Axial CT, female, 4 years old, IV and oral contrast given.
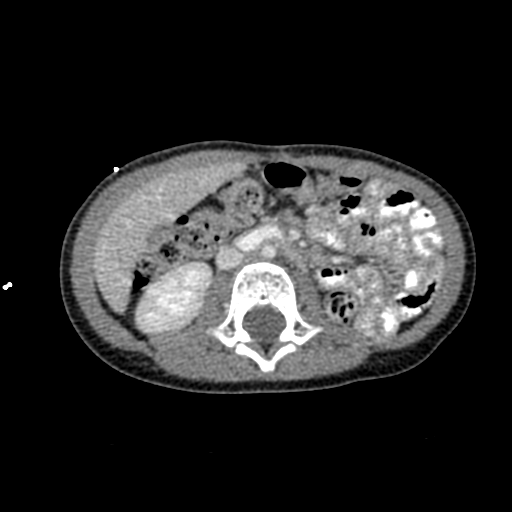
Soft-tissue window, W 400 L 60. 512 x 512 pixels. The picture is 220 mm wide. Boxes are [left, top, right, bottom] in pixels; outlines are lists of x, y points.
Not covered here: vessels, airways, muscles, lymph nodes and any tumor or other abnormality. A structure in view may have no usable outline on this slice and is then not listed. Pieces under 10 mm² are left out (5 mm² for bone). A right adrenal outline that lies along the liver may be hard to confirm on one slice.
Outlined structures:
The liver is at outline 228,163 242,163 244,166 180,216 157,221 151,226 133,272 125,311 120,315 113,310 104,300 94,275 96,240 106,219 130,194 155,178 175,171. Gallbladder: [146, 223, 170, 242]. The duodenum is at outline 268,220 274,220 282,226 286,235 307,265 305,269 295,264 275,243 266,242 251,255 244,255 236,249 232,243 232,240 238,234. Small bowel: outline 373,178 398,184 419,196 433,212 445,243 444,272 433,301 424,310 401,321 395,334 384,339 371,339 354,329 360,312 360,295 354,289 335,286 319,291 312,275 318,265 358,265 366,259 322,245 285,223 279,212 288,206 294,215 302,217 305,208 359,192. Large bowel at outline 274,162 295,162 310,174 347,172 363,175 367,180 352,191 306,205 286,196 272,201 260,210 251,225 231,234 209,258 188,259 156,275 138,289 135,276 149,245 166,236 176,220 234,179 252,175 262,165; [323, 289, 358, 324]. The right kidney is at outline 193,261 205,262 212,274 199,314 188,324 171,331 155,334 141,331 135,324 135,313 145,289 162,274. Bone at outline 258,262 267,262 283,269 293,286 296,309 300,317 308,325 320,329 301,344 291,340 281,341 280,335 286,327 286,318 274,305 270,302 256,303 248,309 241,323 250,338 243,343 247,347 267,361 271,360 280,348 288,344 295,347 293,351 279,358 273,369 268,371 263,371 251,357 237,353 234,344 227,346 214,334 228,315 236,276 244,266. Body surface (skin): outline 208,140 266,145 332,144 360,148 400,161 432,178 457,202 473,239 475,280 461,320 430,355 408,370 318,390 233,394 191,392 142,381 107,364 79,336 64,306 59,264 68,226 90,192 116,168 158,150.